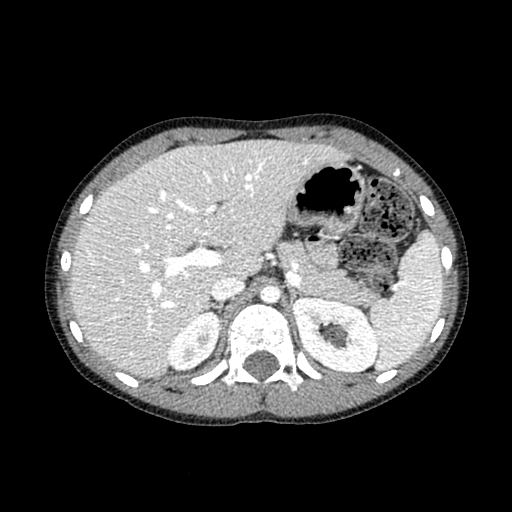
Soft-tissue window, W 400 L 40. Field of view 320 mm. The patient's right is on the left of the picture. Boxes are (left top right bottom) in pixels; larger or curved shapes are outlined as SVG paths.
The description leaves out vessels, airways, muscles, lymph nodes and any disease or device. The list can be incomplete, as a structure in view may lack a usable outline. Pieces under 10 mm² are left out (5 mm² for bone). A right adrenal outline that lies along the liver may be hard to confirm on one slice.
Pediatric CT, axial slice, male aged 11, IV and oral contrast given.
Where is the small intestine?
At (305 233 337 269).
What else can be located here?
- Spinal canal: (245 353 277 377)
- Liver: outline M248 140L328 145L350 157L320 163L301 176L287 202L279 237L272 247L260 253L262 262L259 269L244 280L223 275L212 282L207 308L177 330L167 342L163 375L149 379L122 369L88 342L70 296L74 255L86 216L114 182L166 152L182 147Z
- Spleen: outline M425 229L433 234L439 254L441 300L437 315L425 339L409 359L396 367L377 370L380 350L372 327L370 306L377 299L383 297L387 300L395 293L400 260Z
- Stomach: outline M338 162L348 163L363 174L364 198L353 225L336 237L321 235L312 225L308 227L292 225L288 220V212L290 201L299 183L315 168Z
- Pancreas: outline M291 241L304 242L305 253L318 270H345L347 273L344 276L345 278L357 282L380 295L373 299L366 309H361L336 299L304 294L300 288L301 276L294 271H284L276 251L278 244Z
- Large intestine: outline M372 174L400 186L408 194L414 207L411 231L396 243L397 264L391 272L394 282L380 291L348 277L350 273L340 263L338 256L340 242L360 228L359 221L366 204L367 180Z
- Right kidney: (168 312 218 370)
- Left kidney: outline M302 298L344 304L359 310L371 327L377 343V352L372 363L363 370L343 371L332 369L319 361L304 345L294 315L293 305Z
- Bones: (61 251 71 270); (70 321 82 341); (80 195 92 213); (115 372 138 387); outline M223 360L227 364V367L210 382L205 384H196L191 381L193 378L211 371Z; outline M253 305L268 306L283 316L287 323L294 357L296 359L301 352L320 375L319 378L311 377L296 364L295 372L302 381L294 390L282 379L266 381L280 368V364L277 357L264 348L256 349L247 355L242 363V367L256 382L235 380L228 384L223 379L230 371V327L242 310Z; (376 369 396 382); (420 196 434 215); (430 318 444 341); (441 247 452 269)
- Skin surface: outline M313 113L348 116L381 132L430 176L451 206L465 243L469 287L459 330L439 364L418 383L372 409L336 421L303 425L272 422L226 426L178 423L146 413L85 378L62 348L51 325L44 296L50 239L62 208L82 179L123 140L163 120L185 116L269 120Z